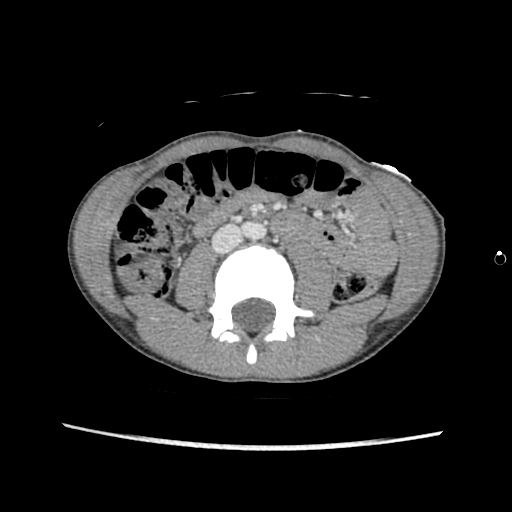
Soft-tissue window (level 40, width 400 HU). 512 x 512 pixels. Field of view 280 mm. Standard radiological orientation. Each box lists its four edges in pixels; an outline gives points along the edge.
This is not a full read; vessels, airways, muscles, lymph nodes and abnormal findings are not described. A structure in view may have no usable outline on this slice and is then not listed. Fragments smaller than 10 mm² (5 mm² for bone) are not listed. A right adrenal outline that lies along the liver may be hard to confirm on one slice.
Axial CT, male, 7 years old, with intravenous contrast.
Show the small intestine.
At left=135, top=183, right=163, bottom=209; outline (224, 190) (236, 194) (247, 192) (264, 194) (269, 197) (269, 200) (267, 202) (252, 203) (236, 209) (217, 227) (212, 234) (202, 238) (195, 237) (192, 233) (192, 228) (199, 212); outline (350, 174) (357, 176) (375, 195) (395, 234) (395, 267) (380, 283) (360, 268) (333, 263) (316, 247) (299, 238) (280, 237) (270, 229) (271, 218) (289, 208) (299, 208) (320, 221) (333, 218) (336, 215) (333, 211) (316, 209) (296, 199) (336, 192); about 28.3 cm² on this slice.
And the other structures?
Large intestine: outline (238, 146) (279, 148) (324, 158) (343, 167) (344, 180) (328, 193) (305, 193) (297, 197) (222, 188) (198, 210) (189, 224) (185, 243) (176, 257) (174, 282) (169, 294) (155, 299) (128, 291) (118, 278) (113, 258) (114, 231) (126, 205) (133, 200) (146, 210) (159, 210) (166, 198) (153, 181) (158, 173) (191, 154); left=330, top=268, right=377, bottom=303; about 45.5 cm² on this slice
Skeleton: outline (251, 246) (273, 249) (285, 260) (293, 279) (294, 305) (312, 313) (311, 316) (296, 315) (293, 319) (294, 335) (288, 335) (285, 340) (265, 338) (273, 329) (276, 311) (269, 300) (261, 297) (247, 297) (232, 306) (233, 326) (226, 331) (238, 337) (235, 341) (221, 341) (211, 333) (214, 317) (210, 308) (215, 300) (217, 273) (230, 255); left=247, top=345, right=256, bottom=363
Outer skin contour: outline (206, 131) (225, 131) (250, 137) (290, 131) (312, 132) (327, 136) (363, 158) (390, 166) (405, 175) (435, 206) (445, 230) (441, 275) (431, 297) (411, 323) (362, 363) (332, 377) (302, 383) (222, 382) (197, 377) (159, 363) (124, 341) (93, 309) (74, 279) (67, 249) (72, 218) (85, 194) (110, 171) (174, 140)